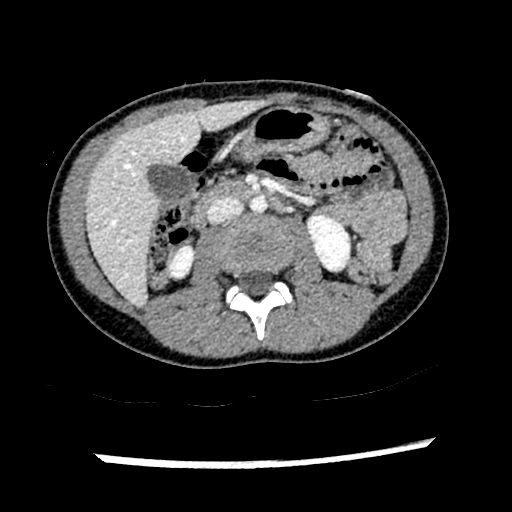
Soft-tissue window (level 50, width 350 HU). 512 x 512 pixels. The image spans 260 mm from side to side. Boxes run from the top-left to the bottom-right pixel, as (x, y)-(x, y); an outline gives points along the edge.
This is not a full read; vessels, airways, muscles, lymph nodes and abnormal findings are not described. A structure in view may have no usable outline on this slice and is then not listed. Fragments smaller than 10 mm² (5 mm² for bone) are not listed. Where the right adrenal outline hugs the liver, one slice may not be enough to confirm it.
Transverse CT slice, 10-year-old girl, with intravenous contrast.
On this slice:
| Label | Position |
|---|---|
| Spinal canal | (245, 272)-(269, 295) |
| Liver | outline (252, 100) (266, 103) (218, 131) (204, 131) (176, 163) (158, 161) (145, 169) (146, 185) (158, 208) (151, 224) (146, 253) (146, 304) (142, 308) (134, 305) (105, 275) (90, 245) (86, 201) (94, 170) (112, 142) (128, 130) (173, 114) (199, 111) (215, 104) |
| Gallbladder | (147, 164)-(191, 201) |
| Stomach | outline (271, 107) (296, 107) (318, 112) (330, 121) (329, 136) (323, 142) (301, 151) (269, 153) (259, 156) (251, 163) (237, 162) (231, 155) (233, 147) (249, 133) (255, 117) |
| Duodenum | outline (217, 184) (246, 185) (254, 191) (265, 191) (276, 196) (281, 196) (287, 201) (284, 205) (285, 213) (281, 214) (272, 209) (267, 198) (262, 194) (254, 196) (248, 203) (245, 203) (236, 195) (227, 194) (214, 199) (209, 204) (206, 211) (206, 224) (202, 229) (197, 229) (191, 219) (193, 210) (202, 196) (210, 188) |
| Small intestine | outline (368, 135) (383, 151) (375, 163) (386, 175) (386, 187) (400, 190) (407, 205) (408, 232) (393, 245) (391, 267) (387, 270) (373, 269) (359, 257) (363, 240) (353, 229) (331, 215) (315, 213) (321, 206) (336, 202) (332, 193) (297, 193) (280, 181) (260, 176) (254, 170) (255, 163) (263, 157) (301, 157) (313, 151) (333, 154) |
| Large intestine | outline (205, 137) (213, 138) (216, 147) (205, 176) (205, 189) (195, 200) (187, 217) (193, 237) (172, 254) (167, 271) (169, 283) (162, 289) (153, 289) (148, 284) (147, 266) (156, 217) (161, 204) (175, 203) (191, 191) (192, 177) (180, 165) (180, 162); outline (346, 124) (357, 126) (362, 129) (366, 133) (366, 135) (364, 137) (352, 139) (344, 148) (339, 149) (337, 151) (326, 150) (324, 146) (333, 138) (340, 127); outline (353, 258) (358, 258) (370, 270) (380, 272) (393, 272) (393, 279) (386, 285) (362, 284) (354, 281) (348, 274) (349, 263) (350, 260); (376, 158)-(394, 187) |
| Right kidney | (169, 245)-(194, 280) |
| Left kidney | (307, 215)-(350, 272) |
| Bones | outline (277, 282) (280, 282) (286, 286) (291, 296) (291, 300) (281, 305) (274, 306) (269, 310) (265, 319) (263, 337) (259, 339) (257, 336) (256, 327) (251, 317) (245, 310) (237, 310) (231, 308) (230, 303) (227, 301) (227, 293) (231, 288) (236, 286) (238, 289) (236, 292) (237, 294) (242, 293) (253, 302) (259, 303) (270, 292) (278, 290) (274, 287) |
| Skin surface | outline (253, 79) (297, 80) (353, 90) (373, 98) (398, 117) (429, 154) (443, 185) (448, 212) (448, 239) (443, 265) (425, 300) (405, 322) (378, 341) (343, 357) (309, 363) (266, 362) (222, 368) (184, 367) (153, 359) (100, 331) (79, 311) (65, 291) (48, 243) (47, 213) (54, 179) (80, 135) (125, 104) (187, 83) |